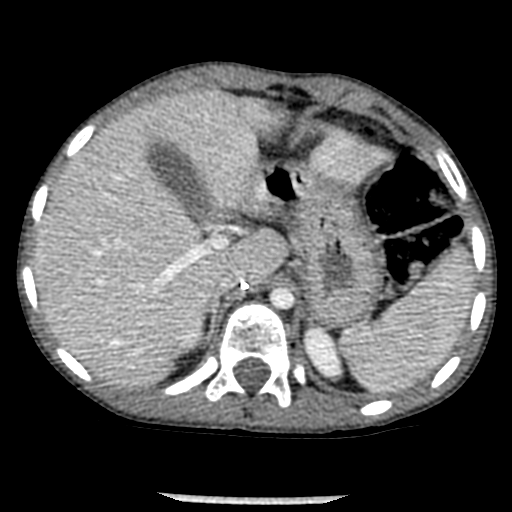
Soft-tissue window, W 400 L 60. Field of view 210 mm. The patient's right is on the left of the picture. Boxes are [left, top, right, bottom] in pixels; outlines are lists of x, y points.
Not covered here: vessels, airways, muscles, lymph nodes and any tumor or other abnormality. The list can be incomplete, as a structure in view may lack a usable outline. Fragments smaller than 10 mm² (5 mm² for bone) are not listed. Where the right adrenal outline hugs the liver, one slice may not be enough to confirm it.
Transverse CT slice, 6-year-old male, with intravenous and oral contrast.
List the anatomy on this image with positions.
Liver: outline 198,91 230,92 279,104 300,116 365,138 390,151 393,156 358,185 350,187 324,175 308,162 310,153 321,141 319,138 309,139 291,150 259,141 257,165 245,193 244,209 237,211 222,201 193,155 181,143 166,135 147,138 139,150 147,175 195,223 213,249 219,250 256,228 269,226 286,240 288,251 283,261 266,276 246,279 214,295 204,304 178,337 170,356 172,368 162,380 148,387 122,385 106,379 80,361 48,323 36,279 42,220 60,176 100,132 141,106
Gallbladder: outline 154,138 163,138 176,143 191,157 220,205 222,219 217,225 202,225 185,212 153,179 144,163 142,151 144,146
Right kidney: [175, 325, 204, 355]
Right adrenal gland: [200, 299, 220, 347]
Spinal canal: [233, 357, 269, 389]
Stomach: outline 274,160 299,164 339,187 350,197 365,223 379,257 381,281 374,306 360,321 338,328 316,324 306,296 308,254 304,245 284,223 260,213 250,204 255,174 263,164
Left adrenal gland: [300, 300, 313, 325]
Left kidney: [304, 326, 342, 380]
Spleen: outline 460,247 464,247 471,257 473,286 463,326 450,350 427,375 411,385 386,392 364,388 342,356 339,348 341,336 389,310 449,253
Large intestine: [353, 120, 383, 140]; outline 403,149 412,149 430,162 461,206 467,228 464,235 413,285 400,292 386,275 382,251 366,215 363,192
Bones: [23, 267, 36, 307]; [32, 186, 47, 221]; [57, 348, 90, 380]; [67, 126, 93, 156]; outline 210,357 213,357 215,359 217,362 217,367 207,377 186,391 177,394 167,394 165,392 165,390 170,386 185,379 198,370; outline 251,304 273,313 285,334 289,362 286,379 290,400 284,407 273,393 260,392 271,375 271,369 260,357 253,355 238,360 231,369 243,392 229,390 214,401 205,393 221,369 220,348 228,320 236,310; [294, 365, 304, 383]; [361, 400, 391, 415]; [432, 357, 459, 387]; outline 439,151 442,151 450,158 459,172 465,187 465,197 463,199 451,186 440,167 437,157; [470, 292, 485, 330]; [472, 226, 485, 270]
Skin surface: outline 202,61 232,61 278,70 329,72 356,78 413,110 451,148 475,188 491,228 497,262 497,299 491,333 477,365 446,399 394,423 309,439 159,426 126,419 100,406 64,378 41,352 25,321 16,281 20,229 38,179 67,137 98,108 151,76